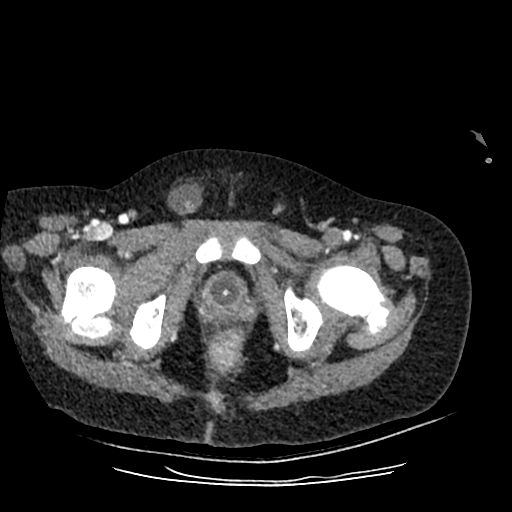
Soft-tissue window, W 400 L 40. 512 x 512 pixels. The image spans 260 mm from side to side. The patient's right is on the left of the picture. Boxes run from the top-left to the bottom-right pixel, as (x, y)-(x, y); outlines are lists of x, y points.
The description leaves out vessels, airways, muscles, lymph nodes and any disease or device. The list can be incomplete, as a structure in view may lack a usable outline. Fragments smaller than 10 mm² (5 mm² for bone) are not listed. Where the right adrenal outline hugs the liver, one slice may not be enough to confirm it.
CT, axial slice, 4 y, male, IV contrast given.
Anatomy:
Right proximal femur: outline (81, 267) (98, 268) (107, 273) (115, 284) (114, 297) (110, 307) (94, 316) (95, 318) (106, 317) (111, 322) (111, 330) (104, 337) (87, 338) (77, 335) (68, 325) (62, 312) (68, 277) (72, 271); 7.8 cm²
Urinary bladder: (200, 269)-(247, 321); 5.2 cm²
Rectum: (206, 326)-(245, 374); 4.1 cm²
Left proximal femur: outline (339, 265) (359, 268) (367, 273) (375, 283) (389, 311) (386, 324) (378, 331) (372, 332) (370, 330) (365, 317) (347, 314) (335, 308) (323, 296) (321, 291) (323, 273) (327, 269); 7.4 cm²
Other bones: (130, 295)-(165, 348); (195, 238)-(221, 263); (232, 238)-(260, 263); (284, 289)-(322, 351)
Skin surface: outline (205, 148) (252, 151) (290, 160) (367, 196) (423, 210) (452, 231) (469, 268) (470, 316) (457, 369) (443, 395) (429, 411) (414, 419) (324, 445) (261, 447) (229, 452) (105, 432) (73, 419) (46, 400) (26, 367) (1, 300) (1, 211) (7, 200) (17, 190) (33, 186) (110, 186) (160, 158)